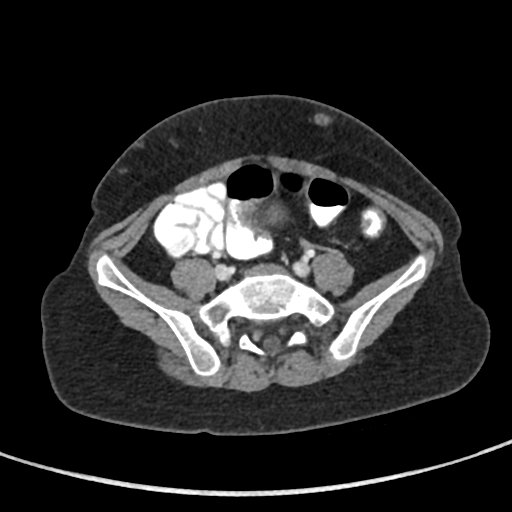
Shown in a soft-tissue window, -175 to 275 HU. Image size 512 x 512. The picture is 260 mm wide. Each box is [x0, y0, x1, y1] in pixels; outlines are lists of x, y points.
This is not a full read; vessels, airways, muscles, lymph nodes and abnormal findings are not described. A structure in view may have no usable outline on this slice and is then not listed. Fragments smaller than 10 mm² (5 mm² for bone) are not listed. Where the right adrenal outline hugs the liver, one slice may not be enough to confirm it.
Transverse CT slice, 5 y, girl, with contrast.
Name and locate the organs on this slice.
Small intestine: outline 218,181 225,187 223,249 204,255 188,251 179,258 173,258 155,237 154,221 175,195; 10.7 cm²
Large intestine: outline 246,162 265,164 278,172 297,172 308,182 313,177 336,181 349,190 350,202 331,222 319,227 303,192 291,195 278,187 262,203 256,215 258,223 271,234 273,249 251,259 236,259 226,251 225,246 225,180 230,172; [360, 205, 386, 238]; 18.0 cm²
Urinary bladder: [258, 200, 289, 229]; 1.9 cm²
Bones: outline 104,255 145,297 166,309 179,311 190,319 195,332 211,346 219,360 219,366 214,373 202,375 195,371 177,336 155,310 131,295 98,282 96,266 99,259; outline 274,274 288,276 315,291 332,307 330,317 320,326 316,326 300,312 269,319 233,315 226,320 229,336 224,343 222,342 219,335 201,318 201,307 247,277; [240, 335, 263, 354]; [289, 332, 305, 344]; outline 420,256 425,260 424,274 419,279 400,288 385,299 373,313 363,329 355,351 344,359 336,359 330,350 330,347 343,330 352,313 393,284
Skin surface: outline 261,94 308,98 350,114 389,141 445,196 459,220 459,253 465,283 489,325 489,345 481,367 463,387 441,399 363,421 288,434 167,433 116,425 71,410 56,396 48,379 42,352 41,305 46,288 70,260 80,241 94,192 102,177 140,135 168,116 211,100